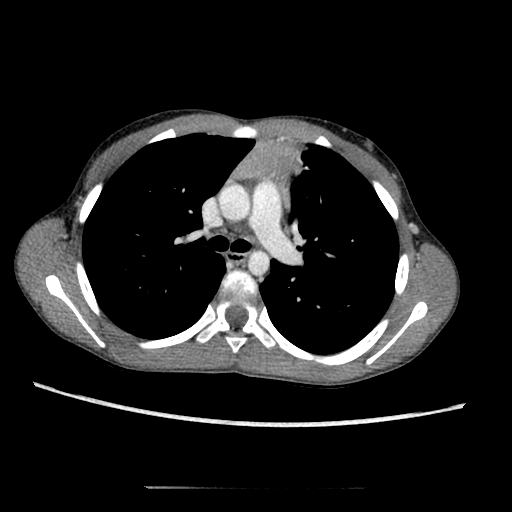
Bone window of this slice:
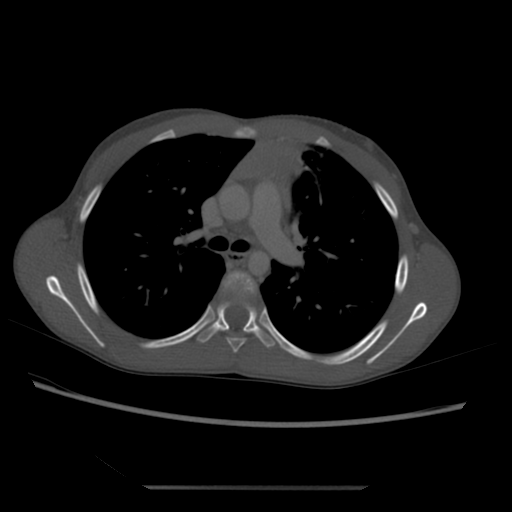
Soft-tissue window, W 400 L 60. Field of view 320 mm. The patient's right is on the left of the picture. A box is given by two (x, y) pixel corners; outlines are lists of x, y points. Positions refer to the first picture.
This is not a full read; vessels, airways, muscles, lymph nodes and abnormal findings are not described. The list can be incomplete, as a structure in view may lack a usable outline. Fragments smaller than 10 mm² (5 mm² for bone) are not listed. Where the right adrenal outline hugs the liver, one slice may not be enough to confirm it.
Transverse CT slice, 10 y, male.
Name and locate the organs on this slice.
[{"structure": "spinal canal", "location": ["(227, 305)-(247, 326)"]},
{"structure": "right lung", "location": ["outline (190, 134) (242, 138) (253, 143) (221, 186) (201, 203) (201, 225) (173, 239) (175, 246) (186, 246) (203, 239) (203, 247) (206, 248) (215, 237) (216, 248) (211, 251) (223, 259) (225, 272) (194, 323) (166, 337) (141, 337) (115, 323) (98, 302) (84, 264) (84, 227) (104, 187) (137, 152) (155, 142)"]},
{"structure": "left lung", "location": ["outline (312, 146) (320, 146) (339, 155) (368, 182) (391, 218) (397, 235) (397, 266) (393, 294) (387, 308) (358, 341) (330, 353) (307, 351) (287, 339) (272, 322) (260, 292) (260, 285) (271, 273) (272, 261) (292, 268) (304, 266) (303, 248) (308, 238) (298, 228) (300, 214) (295, 214) (292, 208) (292, 185) (310, 169) (303, 154)"]},
{"structure": "thymus", "location": ["outline (258, 139) (287, 139) (303, 144) (299, 153) (302, 170) (300, 173) (292, 175) (289, 179) (290, 210) (288, 213) (284, 207) (280, 190) (272, 179) (267, 177) (242, 180) (227, 179) (230, 173) (253, 148)"]},
{"structure": "esophagus", "location": ["(225, 252)-(246, 265)"]},
{"structure": "bones", "location": ["outline (49, 275) (54, 275) (59, 280) (63, 292) (78, 311) (83, 320) (104, 344) (103, 346) (101, 346) (82, 325) (71, 308) (63, 300) (49, 292) (45, 284) (45, 279)", "outline (78, 264) (81, 265) (93, 293) (98, 309) (97, 313) (89, 306) (82, 293) (77, 276)", "outline (97, 185) (101, 187) (99, 194) (85, 219) (83, 221) (80, 221) (79, 215) (82, 206) (88, 194)", "outline (226, 302) (229, 303) (224, 310) (224, 318) (229, 326) (227, 330) (218, 330) (207, 340) (203, 342) (199, 341) (197, 339) (198, 336) (201, 332) (213, 323) (211, 321) (191, 337) (182, 342) (157, 348) (145, 348) (141, 345) (143, 343) (162, 340) (175, 336) (190, 328) (203, 316) (208, 306) (211, 306) (216, 319) (218, 317) (217, 308) (219, 305)", "(151, 129)-(175, 141)", "(224, 271)-(255, 292)", "(226, 337)-(245, 352)", "(234, 127)-(255, 136)", "outline (246, 305) (255, 309) (257, 313) (255, 322) (270, 338) (272, 337) (271, 334) (258, 321) (264, 308) (275, 329) (291, 344) (314, 358) (331, 357) (340, 354) (357, 344) (384, 320) (387, 321) (387, 324) (374, 344) (361, 355) (345, 363) (327, 364) (317, 361) (314, 358) (304, 359) (297, 357) (283, 349) (277, 342) (272, 346) (267, 347) (254, 333) (245, 332) (243, 327) (249, 317)", "(316, 136)-(329, 145)", "outline (420, 301) (424, 302) (427, 306) (427, 311) (425, 315) (422, 318) (412, 322) (384, 352) (371, 363) (368, 364) (366, 361) (385, 346) (402, 328) (410, 316) (415, 305)", "outline (375, 182) (377, 182) (390, 195) (394, 201) (398, 211) (396, 218) (394, 218) (391, 215) (380, 199) (374, 186)", "(395, 255)-(408, 293)"]},
{"structure": "skin surface", "location": ["outline (181, 108) (210, 110) (240, 118) (310, 116) (344, 126) (375, 144) (400, 173) (417, 213) (446, 249) (457, 269) (457, 304) (429, 344) (405, 364) (375, 379) (345, 387) (317, 388) (224, 373) (134, 373) (99, 361) (52, 331) (18, 284) (14, 258) (20, 239) (36, 221) (67, 198) (91, 155) (109, 136) (140, 118)"]}]